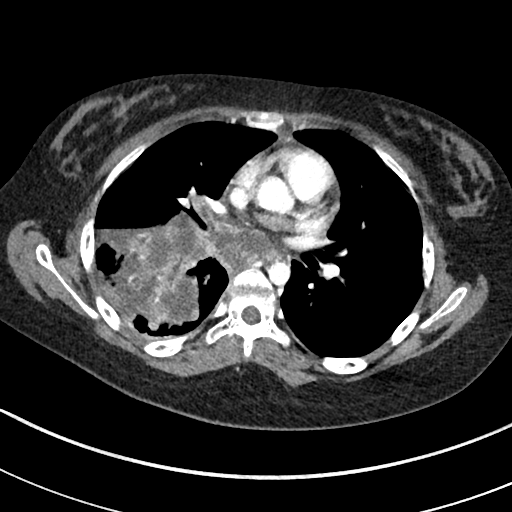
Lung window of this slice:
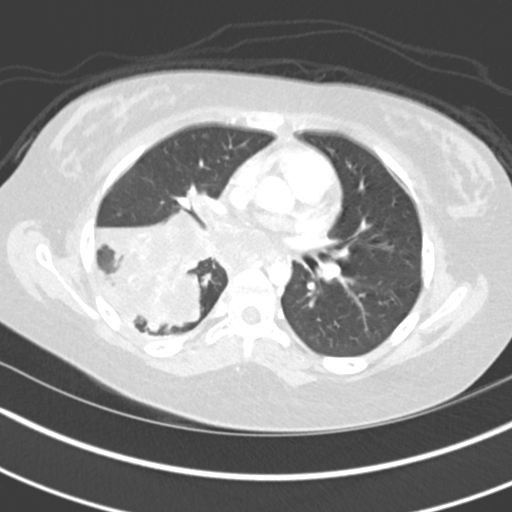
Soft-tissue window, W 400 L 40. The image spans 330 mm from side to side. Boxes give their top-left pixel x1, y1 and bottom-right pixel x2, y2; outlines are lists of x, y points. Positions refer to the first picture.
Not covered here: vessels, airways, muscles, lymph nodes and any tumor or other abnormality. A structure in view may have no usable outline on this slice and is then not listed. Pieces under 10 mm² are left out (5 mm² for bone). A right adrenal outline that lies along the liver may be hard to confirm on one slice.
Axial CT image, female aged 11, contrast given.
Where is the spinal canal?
At x1=243 y1=307 x2=259 y2=323.
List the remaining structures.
Right breast: outline [172, 75, 210, 80, 215, 86, 214, 98, 206, 105, 156, 121, 128, 137, 76, 190, 62, 191, 46, 180, 40, 167, 40, 147, 48, 130, 66, 112, 82, 100, 110, 88]; 39.9 cm²
Right lung: outline [209, 122, 263, 130, 270, 132, 274, 139, 236, 169, 217, 198, 191, 185, 184, 196, 175, 198, 180, 208, 166, 221, 142, 227, 96, 225, 98, 207, 106, 192, 149, 148, 186, 126]; x1=96 y1=246 x2=114 y2=273; x1=136 y1=320 x2=145 y2=330; outline [188, 323, 195, 324, 190, 329, 179, 333, 157, 333, 160, 327, 164, 325, 165, 328, 169, 330, 173, 326, 181, 327]; outline [208, 258, 214, 260, 225, 271, 227, 275, 227, 284, 210, 311, 202, 319, 199, 319, 200, 284, 198, 282, 198, 277, 194, 273, 190, 272, 198, 265, 200, 261] with a hole [207, 273, 210, 275, 210, 278, 208, 280, 208, 283, 203, 286, 201, 282, 203, 280, 203, 276]; 49.3 cm²
Heart: outline [284, 144, 298, 144, 321, 156, 333, 171, 339, 188, 335, 216, 319, 241, 304, 250, 294, 250, 273, 234, 236, 221, 227, 202, 227, 187, 240, 169, 263, 150]; 36.3 cm²
Esophagus: x1=265 y1=248 x2=278 y2=261
Left lung: outline [304, 130, 340, 131, 366, 145, 402, 182, 419, 214, 421, 292, 410, 312, 388, 338, 363, 355, 332, 357, 312, 351, 292, 330, 280, 305, 284, 287, 292, 273, 292, 262, 300, 261, 305, 252, 332, 243, 328, 231, 341, 203, 340, 185, 328, 160, 295, 136] with a hole [319, 261, 334, 262, 340, 268, 340, 275, 325, 280, 317, 273]; 85.0 cm²
Left breast: outline [377, 101, 398, 101, 423, 108, 446, 120, 485, 149, 501, 172, 506, 190, 503, 210, 491, 227, 478, 232, 464, 232, 451, 228, 442, 220, 422, 167, 400, 145, 361, 121, 362, 111]; 38.9 cm²
Bones: outline [40, 244, 46, 246, 49, 250, 51, 262, 60, 277, 76, 295, 97, 314, 96, 317, 92, 317, 88, 314, 58, 277, 51, 270, 42, 265, 38, 261, 36, 257, 36, 248]; x1=80 y1=221 x2=94 y2=269; outline [98, 297, 109, 305, 116, 313, 119, 319, 117, 329, 111, 327, 100, 313, 96, 303]; outline [141, 146, 143, 147, 142, 151, 132, 161, 128, 163, 104, 188, 106, 180, 113, 169, 125, 157]; outline [183, 336, 185, 336, 186, 338, 181, 343, 179, 350, 170, 356, 155, 356, 148, 353, 144, 349, 148, 344, 154, 341, 173, 339]; outline [252, 268, 259, 271, 270, 283, 274, 296, 272, 302, 273, 322, 289, 340, 284, 344, 267, 336, 257, 337, 252, 341, 252, 348, 247, 356, 244, 354, 244, 339, 236, 333, 231, 335, 227, 333, 210, 343, 206, 337, 213, 327, 228, 316, 227, 310, 221, 315, 215, 315, 215, 313, 220, 303, 224, 304, 226, 308, 229, 306, 234, 297, 234, 279, 242, 272] with a hole [248, 305, 254, 305, 260, 312, 261, 319, 256, 324, 249, 325, 241, 318, 241, 311]; x1=246 y1=112 x2=282 y2=129; x1=279 y1=311 x2=282 y2=317; x1=323 y1=358 x2=366 y2=373; outline [377, 150, 387, 154, 401, 168, 410, 181, 411, 188, 386, 163]; outline [414, 313, 417, 315, 417, 321, 415, 325, 401, 341, 394, 344, 392, 342, 392, 335, 395, 330, 406, 318]; outline [458, 288, 466, 289, 465, 294, 459, 303, 451, 311, 437, 318, 434, 318, 425, 327, 420, 327, 444, 304, 451, 294]; x1=423 y1=235 x2=434 y2=285
Skin surface: outline [179, 72, 235, 74, 362, 88, 422, 106, 477, 139, 510, 178, 511, 184, 510, 342, 466, 387, 423, 409, 345, 429, 271, 431, 207, 423, 144, 403, 1, 323, 1, 184, 17, 170, 43, 130, 78, 99, 126, 80]